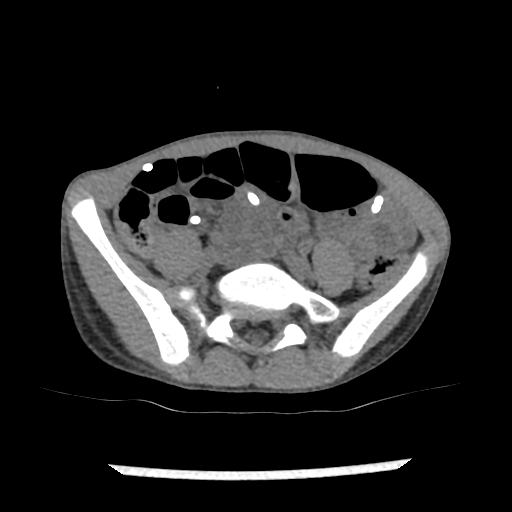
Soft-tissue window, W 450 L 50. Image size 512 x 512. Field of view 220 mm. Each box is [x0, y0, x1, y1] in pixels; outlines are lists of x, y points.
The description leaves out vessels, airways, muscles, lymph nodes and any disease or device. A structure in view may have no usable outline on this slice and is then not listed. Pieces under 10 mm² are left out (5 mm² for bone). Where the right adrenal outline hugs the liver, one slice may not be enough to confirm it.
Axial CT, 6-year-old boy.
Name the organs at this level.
Small intestine and large intestine.
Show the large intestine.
At [112, 186, 154, 259]; outline 241,140 253,140 292,153 354,160 373,175 379,188 371,199 359,205 327,213 312,211 297,200 280,203 246,182 237,147; outline 402,251 406,251 409,256 404,268 397,276 363,295 357,296 352,293 355,272 364,261 375,255 392,256; 19.5 cm².
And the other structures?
Small intestine: outline 227,145 235,147 243,180 248,185 280,206 297,202 304,207 309,234 293,249 252,263 223,267 209,239 220,228 216,219 202,217 194,228 185,226 159,234 154,232 155,198 149,191 130,183 138,170 159,158 200,155; outline 384,188 408,212 415,225 417,237 410,247 397,249 392,253 373,253 356,263 348,246 342,240 320,236 315,224 315,215 332,215 357,208 371,201; 30.0 cm²
Bones: outline 89,198 93,200 102,229 120,259 137,277 160,292 172,314 183,326 188,340 188,355 179,363 171,364 162,359 154,333 138,303 72,215 74,206; [180, 290, 192, 299]; [192, 307, 205, 327]; [206, 313, 232, 342]; outline 251,264 269,264 281,270 306,290 333,304 338,310 337,316 329,320 314,321 308,311 295,302 282,309 267,309 231,301 224,297 219,288 222,278; [274, 324, 305, 349]; outline 419,253 426,258 426,271 420,281 377,325 356,353 350,356 343,356 334,351 333,348 338,337 355,315 386,294 403,277
Skin surface: outline 253,131 303,134 371,156 408,176 437,203 447,222 449,251 441,281 425,318 409,340 376,367 340,385 311,393 200,391 161,383 109,365 82,340 66,300 60,261 60,214 68,187 87,172 127,162 189,138 220,132